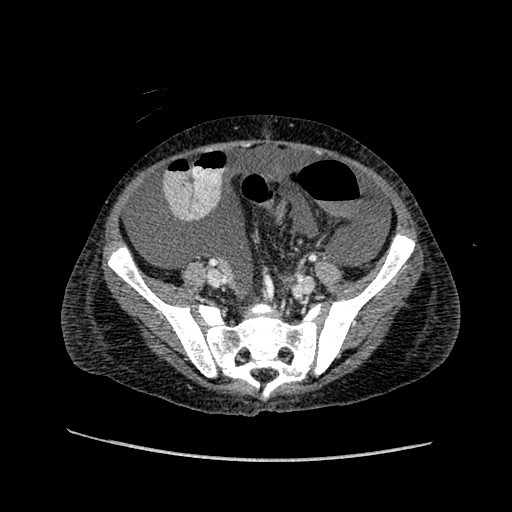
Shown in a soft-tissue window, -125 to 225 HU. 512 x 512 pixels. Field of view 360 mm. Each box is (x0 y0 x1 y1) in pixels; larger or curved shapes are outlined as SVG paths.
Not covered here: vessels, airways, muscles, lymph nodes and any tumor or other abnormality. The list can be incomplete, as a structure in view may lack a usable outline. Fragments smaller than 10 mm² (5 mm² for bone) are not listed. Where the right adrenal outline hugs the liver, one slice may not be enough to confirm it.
Axial CT, boy, 12 years old.
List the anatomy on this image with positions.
Small intestine: outline M206 150H222L226 155L219 200L202 217L188 221L180 220L172 211L164 195L163 177L166 166L174 159Z; about 17.4 cm² on this slice
Large intestine: (239 172 274 210); (274 200 286 225); outline M320 158L343 160L357 176L361 188V204L355 217L343 219L328 212L288 178V174L292 170Z; about 21.3 cm² on this slice
Skeleton: outline M124 247L152 293L168 305L189 308L207 345V333L212 326L200 313L201 305L217 308L222 324L234 328L245 320L260 316L296 326L303 323L310 310L320 304L318 313L311 320L316 325L314 356L304 376L299 380L282 382L266 396L267 384L279 376L276 368L270 365L251 368L249 374L259 383L257 387L245 379L225 373L211 352L215 374L205 375L190 359L162 312L108 264L112 254Z with a hole M283 345L294 352L289 366L272 361Z with a hole M243 346L257 361L236 367L233 357Z; (254 305 269 312); outline M397 235L410 239L414 243L413 249L395 275L358 310L339 351L328 366L317 374L315 369L319 337L332 304L358 296L375 279L385 263Z
Outer skin contour: outline M250 114L303 118L331 126L375 153L408 187L447 263L459 299L460 321L455 343L444 361L431 372L411 383L356 403L243 416L205 413L171 403L108 377L87 372L70 358L60 321L64 292L94 222L113 188L140 158L171 136L208 120Z